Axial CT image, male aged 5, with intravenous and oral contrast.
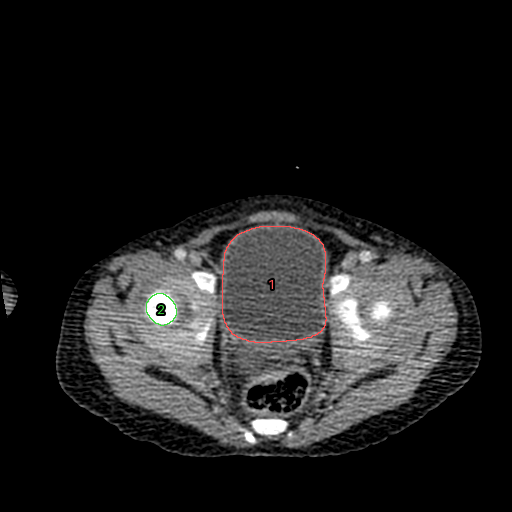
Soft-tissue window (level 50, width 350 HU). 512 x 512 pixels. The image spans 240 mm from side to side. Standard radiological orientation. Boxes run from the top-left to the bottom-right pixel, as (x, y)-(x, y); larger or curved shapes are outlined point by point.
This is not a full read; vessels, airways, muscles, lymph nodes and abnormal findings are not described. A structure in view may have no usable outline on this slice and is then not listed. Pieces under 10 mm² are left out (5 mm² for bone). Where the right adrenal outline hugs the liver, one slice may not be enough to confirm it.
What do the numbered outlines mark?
1: urinary bladder
2: right femoral head
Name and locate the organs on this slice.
- Urinary bladder: outline (259, 226) (299, 228) (313, 234) (323, 244) (325, 273) (322, 287) (326, 320) (317, 334) (296, 340) (254, 342) (237, 337) (226, 326) (222, 314) (224, 252) (237, 234); 24.1 cm²
- Rectum: outline (284, 360) (299, 362) (307, 369) (311, 378) (311, 391) (303, 409) (290, 417) (274, 419) (261, 419) (248, 414) (241, 402) (241, 392) (246, 378) (259, 366); 7.5 cm²
- Right femoral head: (146, 293)-(176, 325); 1.7 cm²
- Left femoral head: (367, 296)-(392, 325); 1.3 cm²
- Other bones: (193, 272)-(213, 292); (196, 332)-(206, 342); (246, 433)-(253, 441); (252, 420)-(286, 433); (332, 276)-(348, 293); outline (348, 300) (353, 300) (357, 304) (355, 310) (355, 319) (358, 321) (359, 327) (368, 334) (368, 337) (363, 340) (360, 340) (355, 337) (353, 335) (353, 329) (349, 327) (349, 325) (343, 320) (343, 316) (340, 311) (340, 305)
- Skin surface: outline (262, 194) (297, 195) (330, 204) (408, 238) (453, 270) (471, 293) (481, 328) (480, 358) (465, 384) (425, 416) (393, 436) (357, 451) (322, 457) (181, 455) (134, 439) (76, 403) (58, 379) (56, 350) (66, 304) (82, 275) (102, 258) (139, 236) (223, 202)